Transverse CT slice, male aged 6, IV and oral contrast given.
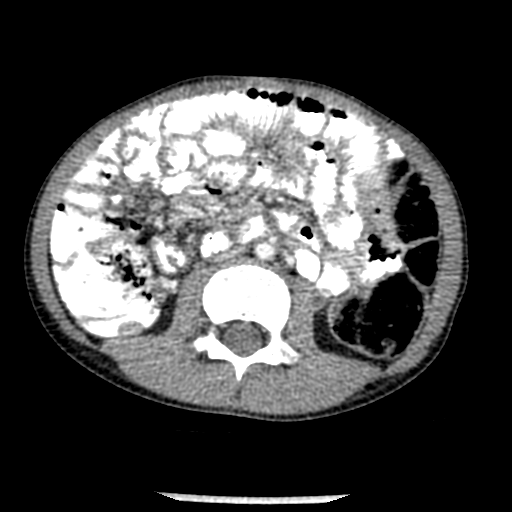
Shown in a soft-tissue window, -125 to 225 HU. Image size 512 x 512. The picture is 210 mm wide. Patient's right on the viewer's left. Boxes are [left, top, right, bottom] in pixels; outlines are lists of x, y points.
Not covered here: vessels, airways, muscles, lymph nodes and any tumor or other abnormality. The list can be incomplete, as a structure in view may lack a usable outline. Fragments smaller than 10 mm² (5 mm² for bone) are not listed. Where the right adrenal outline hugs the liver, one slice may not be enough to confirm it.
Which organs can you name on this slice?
Large bowel and small bowel.
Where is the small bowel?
Outline 240,86 278,88 337,104 372,120 399,144 402,154 390,160 384,178 389,228 401,258 395,269 345,291 327,292 295,268 292,254 282,238 267,236 191,262 180,273 176,286 168,289 160,275 144,219 136,211 115,204 92,186 75,180 75,173 91,153 143,110 183,96.
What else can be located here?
- Large bowel: outline 69,185 95,190 110,204 138,215 143,221 162,288 163,303 157,321 137,335 102,337 84,331 72,319 57,291 51,270 50,233 58,199; outline 399,158 406,158 417,167 437,200 441,219 440,265 419,336 396,360 381,361 339,342 329,328 328,308 337,298 396,272 403,264 404,252 392,224 387,187 388,169
- Bone: outline 243,264 268,270 285,282 290,300 288,317 279,336 296,353 297,359 293,363 251,363 238,379 229,360 211,358 206,349 198,350 194,342 212,333 220,343 242,358 270,342 271,332 260,323 239,318 215,323 204,309 204,288 213,275
- Body surface (skin): outline 212,74 302,80 344,92 408,129 432,151 449,175 465,217 467,282 440,351 423,371 399,389 357,409 302,422 260,421 188,411 150,401 97,376 70,357 40,322 26,286 23,253 30,212 51,168 84,131 114,110 174,82